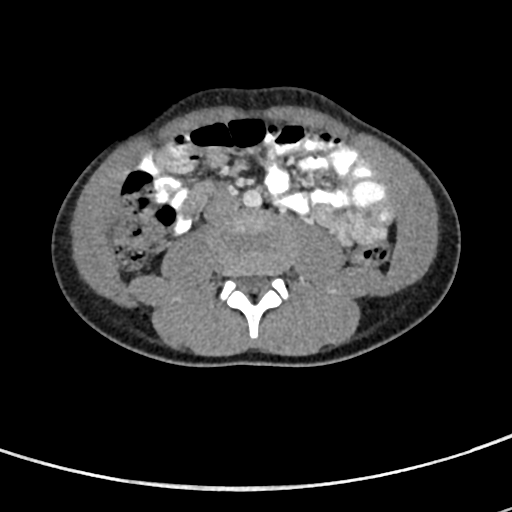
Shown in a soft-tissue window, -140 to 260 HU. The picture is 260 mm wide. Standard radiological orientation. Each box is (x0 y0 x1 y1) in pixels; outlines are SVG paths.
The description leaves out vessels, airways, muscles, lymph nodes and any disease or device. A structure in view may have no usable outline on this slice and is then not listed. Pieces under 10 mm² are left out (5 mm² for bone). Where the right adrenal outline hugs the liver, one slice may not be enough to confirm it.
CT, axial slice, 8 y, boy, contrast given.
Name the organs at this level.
Small intestine and large intestine.
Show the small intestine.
Outline M184 131L190 144L195 148H221L229 153V158L216 170L198 168L186 172L181 176L182 180L189 184L210 178L228 183L217 190L200 209L190 229L176 237L178 212L171 203L157 201L153 186L154 176L139 164L159 144Z; outline M279 122L302 124L333 134L363 158L391 199L393 220L384 239L345 248L340 244L334 227H324L311 215L297 213L270 201L264 184L265 173L256 161L255 151L265 140L269 125Z with a hole M290 152L299 157L297 167L300 172L329 171L336 177V188L331 192L319 187L293 192L289 186L290 175L282 166L283 155Z.
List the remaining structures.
- Large intestine: outline M132 169L142 170L152 176L155 202L159 205L169 204L177 217L172 229L174 239L171 244L144 266L126 271L116 263L111 253L107 231L116 219V197L120 184Z; (188 118 267 148); (349 242 390 266)
- Bones: outline M276 279L282 280L287 292V297L283 298L280 296L279 297L281 302L278 305L275 307L267 308L261 314L258 322L257 336L252 338L249 333L248 321L245 314L240 309L228 305L227 299H222L221 297L225 283L232 281L235 284V287L232 290L240 291L252 305H256L270 290L279 296L280 295L272 285V282Z
- Skin surface: outline M262 86H296L318 92L393 136L428 165L449 195L459 223V259L449 289L432 312L405 333L366 353L325 365L193 367L155 360L114 343L73 310L54 274L52 231L66 194L82 171L107 146L179 98L207 88Z